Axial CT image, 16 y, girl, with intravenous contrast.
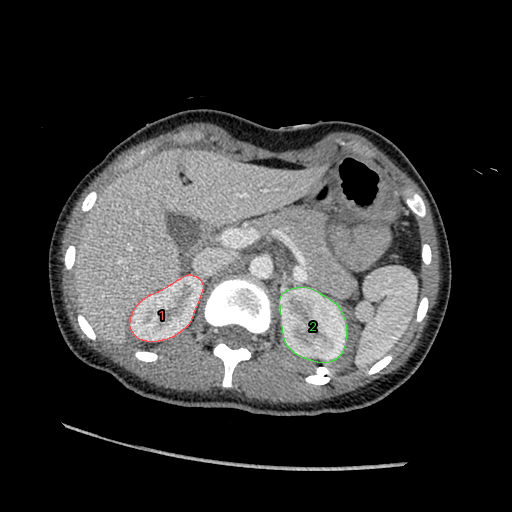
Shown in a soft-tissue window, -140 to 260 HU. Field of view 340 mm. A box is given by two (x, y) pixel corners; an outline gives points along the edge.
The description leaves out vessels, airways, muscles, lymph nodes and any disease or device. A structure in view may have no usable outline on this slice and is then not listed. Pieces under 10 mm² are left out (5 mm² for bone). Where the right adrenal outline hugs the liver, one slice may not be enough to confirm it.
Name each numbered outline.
1: right kidney
2: left kidney
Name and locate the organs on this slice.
| Structure | Location |
|---|---|
| Vertebral canal | (219, 323)-(248, 348) |
| Liver | outline (173, 148) (206, 151) (255, 166) (284, 170) (328, 167) (316, 185) (294, 201) (221, 227) (193, 215) (167, 211) (164, 226) (179, 251) (180, 274) (139, 299) (127, 314) (124, 344) (111, 343) (92, 327) (77, 300) (74, 272) (80, 234) (90, 210) (114, 180) |
| Gallbladder | (166, 213)-(212, 257) |
| Spleen | outline (389, 265) (403, 266) (417, 279) (415, 309) (407, 328) (396, 344) (379, 359) (360, 367) (355, 363) (355, 356) (366, 322) (356, 318) (355, 309) (359, 302) (366, 299) (362, 283) (370, 272) |
| Stomach | outline (345, 154) (367, 160) (389, 180) (397, 200) (397, 212) (392, 222) (387, 224) (350, 222) (340, 216) (332, 202) (324, 206) (308, 203) (310, 193) (324, 181) (334, 164) |
| Pancreas | outline (290, 209) (316, 210) (324, 215) (326, 219) (323, 233) (327, 248) (353, 282) (353, 290) (345, 299) (339, 299) (310, 283) (304, 257) (282, 229) (260, 230) (250, 225) (253, 219) |
| Small bowel | (328, 224)-(392, 271) |
| Right kidney | outline (188, 274) (198, 277) (203, 284) (199, 301) (189, 324) (167, 339) (146, 341) (137, 338) (129, 326) (130, 316) (135, 306) (148, 295) |
| Left kidney | outline (296, 287) (311, 288) (329, 298) (340, 308) (346, 324) (346, 339) (343, 351) (336, 359) (329, 362) (313, 361) (297, 355) (286, 345) (282, 333) (279, 299) (283, 292) |
| Bone | (65, 246)-(75, 269); (78, 315)-(95, 339); (82, 192)-(96, 211); (135, 351)-(157, 362); outline (234, 279) (245, 280) (254, 284) (262, 289) (267, 296) (270, 322) (264, 331) (252, 332) (236, 323) (216, 326) (207, 321) (204, 312) (211, 293) (222, 282); outline (220, 343) (225, 344) (230, 349) (239, 349) (242, 347) (250, 353) (249, 359) (240, 360) (236, 364) (232, 372) (231, 385) (229, 387) (225, 387) (222, 384) (225, 370) (224, 363) (213, 352) (215, 347); (306, 375)-(329, 385); (368, 356)-(391, 374); outline (415, 194) (420, 197) (425, 208) (425, 213) (422, 216) (417, 214) (407, 203) (407, 200) (412, 199); (417, 298)-(428, 321); (422, 244)-(431, 264) |
| Body surface (skin) | outline (191, 108) (220, 110) (270, 127) (327, 120) (359, 124) (393, 143) (417, 171) (433, 197) (443, 223) (451, 262) (451, 286) (443, 319) (427, 354) (417, 369) (391, 393) (371, 405) (351, 411) (291, 417) (258, 415) (227, 407) (177, 407) (137, 395) (112, 376) (83, 362) (70, 349) (56, 320) (48, 278) (50, 242) (66, 201) (80, 181) (130, 135) (155, 120) |